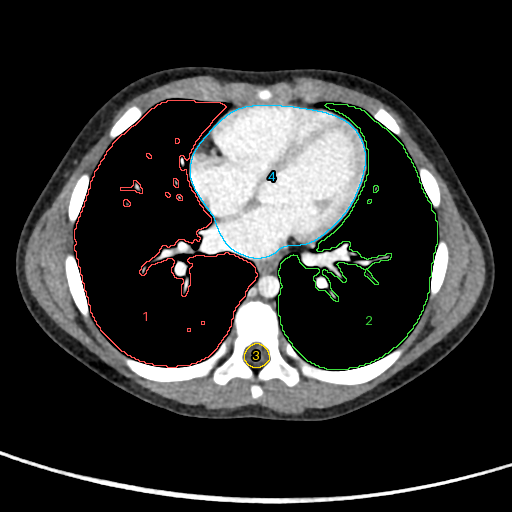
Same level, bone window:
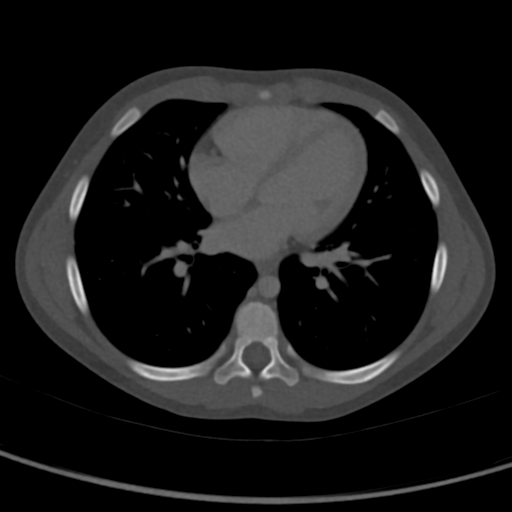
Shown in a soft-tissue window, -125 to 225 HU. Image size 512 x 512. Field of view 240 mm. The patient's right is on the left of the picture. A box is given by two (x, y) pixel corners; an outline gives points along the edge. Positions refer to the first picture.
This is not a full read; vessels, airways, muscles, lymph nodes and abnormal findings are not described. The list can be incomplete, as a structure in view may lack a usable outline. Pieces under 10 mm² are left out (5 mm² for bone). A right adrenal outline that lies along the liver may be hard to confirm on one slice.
CT, axial slice, female, 5 years old, contrast given.
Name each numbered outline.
1: right lung
2: left lung
3: spinal canal
4: heart
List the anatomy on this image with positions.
Right lung: outline (167, 100) (220, 102) (226, 106) (195, 142) (189, 158) (179, 157) (179, 166) (186, 169) (189, 185) (211, 217) (211, 222) (196, 232) (199, 241) (195, 239) (191, 243) (179, 239) (169, 247) (163, 245) (139, 272) (143, 275) (151, 264) (172, 258) (171, 271) (175, 277) (183, 279) (183, 296) (190, 284) (189, 268) (192, 264) (187, 259) (195, 255) (215, 256) (228, 252) (250, 262) (257, 273) (235, 308) (231, 326) (217, 348) (196, 363) (176, 367) (139, 361) (121, 351) (100, 330) (90, 312) (74, 250) (74, 229) (94, 171) (106, 151) (151, 108); 64.7 cm²
Heart: outline (252, 105) (293, 106) (335, 115) (356, 130) (365, 151) (361, 182) (342, 217) (314, 241) (284, 246) (261, 258) (240, 254) (225, 243) (190, 178) (192, 155) (203, 138) (227, 114); 44.9 cm²
Spinal canal: outline (254, 343) (259, 343) (263, 345) (267, 349) (269, 354) (269, 360) (260, 367) (252, 367) (248, 365) (244, 360) (244, 353) (246, 349)
Esophagus: (258, 261)-(272, 273)
Left lung: outline (326, 103) (347, 104) (364, 110) (403, 145) (437, 221) (437, 244) (431, 264) (429, 292) (417, 322) (388, 353) (370, 363) (348, 369) (326, 369) (307, 361) (284, 334) (278, 315) (278, 295) (282, 286) (278, 270) (280, 263) (290, 255) (297, 255) (306, 268) (318, 268) (319, 272) (313, 277) (315, 286) (325, 290) (336, 301) (338, 297) (322, 274) (323, 269) (344, 282) (346, 279) (336, 264) (338, 262) (356, 264) (365, 269) (391, 256) (387, 253) (366, 259) (349, 249) (348, 241) (330, 249) (316, 250) (318, 243) (349, 214) (368, 173) (368, 150) (360, 129) (341, 113) (326, 107); 49.8 cm²
Bones: outline (68, 257) (73, 258) (75, 261) (81, 280) (83, 293) (87, 305) (87, 310) (84, 314) (77, 306) (68, 285) (66, 275) (66, 260); outline (83, 176) (87, 177) (87, 188) (76, 217) (74, 219) (71, 219) (68, 211) (69, 203) (76, 184); (111, 107)-(140, 136); outline (224, 344) (224, 351) (213, 362) (211, 367) (204, 375) (186, 380) (167, 382) (151, 380) (135, 372) (128, 364) (129, 360) (159, 368) (184, 368) (194, 366) (209, 360); outline (249, 302) (265, 304) (275, 314) (277, 348) (282, 359) (296, 371) (298, 380) (295, 384) (290, 386) (278, 377) (266, 380) (259, 376) (271, 359) (270, 351) (260, 341) (253, 341) (243, 349) (242, 360) (251, 371) (249, 377) (235, 376) (224, 384) (219, 384) (214, 380) (216, 371) (234, 352) (235, 341) (238, 337) (237, 314); (251, 386)-(262, 397); (259, 91)-(270, 98); (286, 345)-(295, 356); outline (395, 352) (399, 352) (397, 358) (386, 369) (370, 380) (358, 384) (339, 384) (324, 381) (311, 375) (308, 375) (303, 371) (303, 367) (305, 365) (315, 370) (327, 372) (352, 370) (377, 362); (375, 109)-(399, 133); (421, 170)-(439, 205); outline (442, 243) (445, 245) (447, 249) (447, 265) (443, 281) (439, 289) (436, 292) (433, 292) (431, 282) (434, 260) (438, 248)
Skin surface: outline (193, 66) (344, 72) (386, 89) (419, 117) (443, 150) (473, 204) (487, 233) (494, 262) (493, 286) (487, 305) (472, 329) (447, 355) (391, 393) (337, 417) (313, 421) (250, 417) (215, 419) (175, 413) (132, 395) (74, 358) (41, 328) (22, 297) (16, 274) (19, 238) (36, 200) (82, 128) (110, 98) (147, 75)